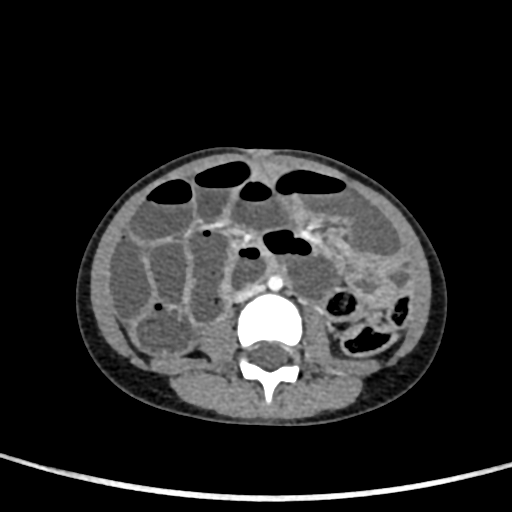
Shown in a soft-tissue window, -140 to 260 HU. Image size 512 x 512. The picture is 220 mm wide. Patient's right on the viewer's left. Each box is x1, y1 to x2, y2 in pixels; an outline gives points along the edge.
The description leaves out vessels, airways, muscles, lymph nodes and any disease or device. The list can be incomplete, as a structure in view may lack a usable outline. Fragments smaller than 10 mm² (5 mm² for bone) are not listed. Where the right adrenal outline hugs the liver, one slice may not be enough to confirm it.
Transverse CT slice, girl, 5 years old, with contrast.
Anatomy:
The small intestine is at outline [248, 157, 333, 174, 368, 194, 389, 214, 401, 233, 411, 267, 413, 289, 398, 292, 381, 322, 373, 325, 367, 321, 362, 296, 353, 287, 339, 285, 318, 304, 313, 304, 297, 297, 283, 277, 272, 272, 238, 294, 226, 319, 206, 331, 188, 353, 173, 357, 143, 353, 132, 344, 108, 297, 107, 266, 118, 234, 141, 200, 158, 183, 188, 176, 220, 162]. The large intestine is at outline [340, 287, 351, 288, 359, 295, 364, 308, 365, 321, 371, 326, 380, 326, 396, 296, 410, 291, 412, 293, 411, 315, 407, 325, 398, 332, 400, 338, 377, 355, 365, 358, 347, 356, 340, 346, 340, 336, 348, 324, 346, 322, 330, 323, 322, 315, 324, 300]. Bones at outline [270, 294, 286, 299, 296, 308, 301, 320, 299, 340, 294, 345, 288, 345, 277, 340, 258, 340, 248, 346, 243, 346, 237, 333, 238, 320, 242, 310, 255, 299]; outline [242, 360, 245, 360, 249, 364, 253, 364, 267, 372, 275, 371, 284, 366, 297, 366, 297, 376, 295, 381, 293, 382, 281, 380, 275, 386, 271, 395, 271, 400, 267, 402, 262, 383, 258, 379, 247, 379, 244, 377, 240, 368, 240, 362]. Skin surface: outline [262, 148, 296, 150, 321, 156, 379, 183, 415, 218, 429, 239, 442, 269, 446, 316, 443, 334, 431, 363, 421, 377, 393, 401, 340, 423, 320, 427, 230, 424, 152, 407, 124, 392, 101, 371, 80, 332, 75, 298, 78, 271, 90, 238, 116, 200, 143, 178, 188, 154, 214, 149].